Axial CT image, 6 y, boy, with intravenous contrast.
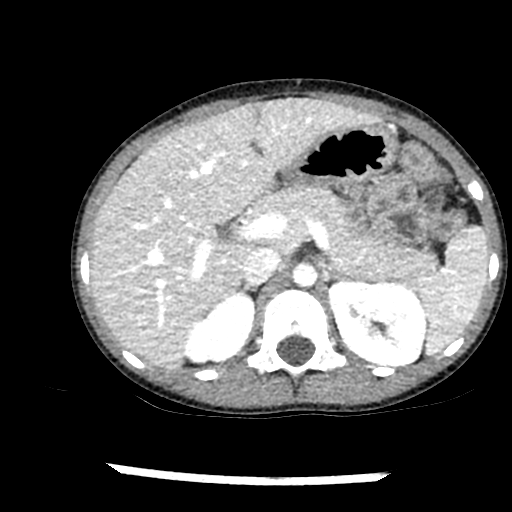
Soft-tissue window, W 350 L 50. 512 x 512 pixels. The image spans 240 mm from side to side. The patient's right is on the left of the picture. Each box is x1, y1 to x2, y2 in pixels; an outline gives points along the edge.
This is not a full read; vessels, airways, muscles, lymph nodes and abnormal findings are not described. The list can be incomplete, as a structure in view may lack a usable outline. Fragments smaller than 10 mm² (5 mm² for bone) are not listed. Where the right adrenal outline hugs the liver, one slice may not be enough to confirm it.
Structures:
- Spinal canal: x1=276 y1=335 x2=315 y2=366
- Liver: outline [282, 98, 336, 102, 371, 114, 381, 121, 341, 127, 323, 134, 295, 159, 281, 166, 256, 199, 219, 224, 215, 229, 219, 240, 249, 246, 242, 263, 239, 288, 218, 300, 188, 328, 182, 344, 186, 360, 180, 367, 158, 367, 136, 357, 113, 336, 92, 297, 88, 246, 100, 206, 131, 163, 165, 134, 230, 108]
- Spleen: outline [470, 226, 482, 228, 488, 240, 488, 271, 481, 298, 461, 333, 443, 349, 426, 355, 427, 317, 420, 296, 422, 287, 432, 274, 446, 270, 450, 240]
- Stomach: outline [378, 124, 387, 127, 398, 142, 395, 158, 384, 172, 358, 183, 315, 184, 290, 179, 280, 171, 330, 132]
- Pancreas: outline [305, 184, 332, 190, 365, 229, 402, 246, 433, 253, 438, 262, 436, 269, 425, 277, 418, 291, 398, 281, 337, 279, 331, 273, 328, 235, 317, 220, 273, 209, 258, 215, 243, 228, 235, 226, 243, 211, 264, 195, 283, 186]
- Small intestine: outline [400, 171, 406, 172, 417, 187, 444, 188, 443, 204, 433, 209, 425, 221, 425, 230, 430, 238, 426, 244, 402, 244, 363, 226, 356, 212, 347, 205, 336, 189, 336, 186, 362, 184, 376, 176]
- Large intestine: x1=396 y1=140 x2=453 y2=186; x1=427 y1=207 x2=468 y2=242
- Right kidney: outline [238, 292, 247, 293, 252, 298, 254, 305, 253, 321, 242, 347, 233, 356, 221, 362, 207, 360, 198, 363, 190, 360, 184, 352, 184, 345, 190, 329, 219, 302]
- Left kidney: outline [339, 281, 389, 282, 410, 288, 418, 297, 426, 319, 423, 343, 417, 358, 406, 364, 386, 366, 354, 353, 340, 334, 329, 301, 328, 291, 332, 284]
- Bones: x1=80 y1=254 x2=89 y2=283; x1=122 y1=351 x2=144 y2=368; x1=195 y1=369 x2=217 y2=380; outline [293, 290, 306, 292, 319, 302, 326, 316, 327, 337, 333, 342, 332, 349, 345, 358, 342, 366, 325, 370, 309, 367, 294, 374, 281, 367, 272, 371, 265, 369, 260, 371, 248, 364, 247, 359, 258, 352, 261, 346, 257, 341, 263, 337, 267, 306, 276, 297] with a hole [293, 334, 307, 337, 315, 346, 312, 356, 301, 366, 291, 366, 275, 349, 282, 339]; x1=373 y1=366 x2=393 y2=376; x1=444 y1=338 x2=463 y2=355; x1=468 y1=181 x2=482 y2=199; x1=489 y1=254 x2=498 y2=279
- Skin surface: outline [276, 78, 350, 82, 415, 106, 462, 146, 493, 191, 510, 241, 510, 276, 495, 317, 477, 348, 460, 367, 435, 386, 408, 400, 360, 415, 284, 412, 260, 417, 232, 417, 187, 407, 147, 391, 120, 372, 97, 346, 80, 315, 70, 270, 74, 225, 90, 183, 111, 153, 144, 124, 194, 96, 229, 84]